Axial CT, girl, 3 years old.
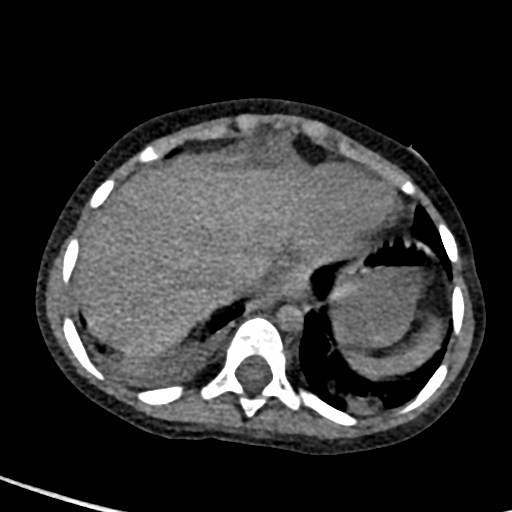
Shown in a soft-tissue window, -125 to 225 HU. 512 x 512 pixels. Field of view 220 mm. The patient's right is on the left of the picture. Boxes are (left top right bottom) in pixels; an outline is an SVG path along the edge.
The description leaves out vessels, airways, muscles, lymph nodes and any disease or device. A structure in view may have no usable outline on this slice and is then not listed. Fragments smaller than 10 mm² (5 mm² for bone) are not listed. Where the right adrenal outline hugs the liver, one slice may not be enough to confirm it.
Outlined structures:
Spinal canal: (236 356 270 391)
Left lung: outline M309 315H313L317 319V323L321 331L320 341L322 347L324 348L322 354L325 359V364L323 367L325 376L321 382V385L330 398H335L338 400L340 404L339 407H335L322 398L320 392L312 387L302 368V363L300 360V347L306 331V318Z; outline M332 371L346 379L349 377L352 382L365 383L367 387L365 390L358 392L355 390L351 383L344 386L341 385L332 373Z; (391 370 427 400); outline M418 209H423L425 211L433 227L437 231L439 239L441 241L443 257L432 244L421 239L414 232V223L416 220V212Z
Heart: outline M327 163L354 166L387 181L397 196L393 218L374 234L349 243H324L308 236L301 222L303 184L314 168Z
Esophagus: (281 273 307 298)
Liver: outline M189 156L228 158L290 172L300 180L298 219L310 240L332 246L367 240L370 243L346 259L293 269L264 279L204 314L191 327L177 352L157 361L144 362L103 340L86 319L78 300L76 283L80 245L91 223L131 178L159 162Z
Spleen: outline M429 316H436L442 321L441 341L432 356L411 371L383 376L361 373L349 364L341 351L346 350L372 358L393 356L404 351L412 344L423 321Z
Stomach: outline M390 238H405L424 245L435 255L436 265L409 325L397 341L374 348L345 345L336 338L332 325L336 282L341 273L374 244Z
Bones: (63 240 78 280); outline M67 319L70 320L72 323L89 362L101 375L100 378L89 371L80 362L70 347L64 333V325Z; (91 181 113 206); (139 387 180 404); (141 148 156 160); outline M256 318L267 321L279 336L280 352L284 358L285 379L299 400L296 408L289 406L276 395H264L263 391L273 379V374L265 357L256 351L247 355L234 370L235 378L241 386L240 392L226 390L208 398L202 394L203 389L225 367L228 350L238 330L243 324Z; (241 398 264 415); outline M302 393L310 394L316 397L336 410L346 414L353 419L354 422L348 425L342 424L335 422L322 415L317 410L305 403L302 397Z; outline M441 366H444L446 370L441 383L419 405L405 411L404 410L416 400L421 391Z; (439 225 457 260); (452 287 463 332)
Skin surface: outline M242 98L294 100L355 119L422 156L455 204L471 243L484 299L485 328L475 361L454 401L438 419L416 435L386 447L342 455H308L226 441L161 437L124 421L89 399L72 384L52 357L38 324L36 282L48 238L73 190L95 162L139 124L181 108Z